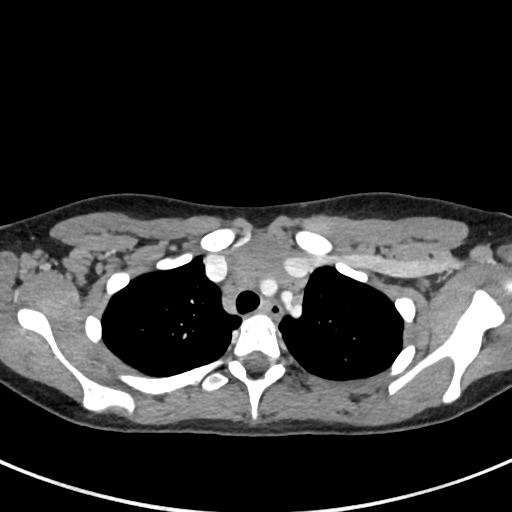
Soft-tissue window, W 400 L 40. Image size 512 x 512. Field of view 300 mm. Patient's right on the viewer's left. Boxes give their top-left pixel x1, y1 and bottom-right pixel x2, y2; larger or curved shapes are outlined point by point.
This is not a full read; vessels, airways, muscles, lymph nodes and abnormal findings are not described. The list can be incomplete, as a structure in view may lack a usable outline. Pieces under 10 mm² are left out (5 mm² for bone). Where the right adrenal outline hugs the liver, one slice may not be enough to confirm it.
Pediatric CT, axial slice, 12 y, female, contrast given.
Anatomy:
| Organ or tissue | Where |
|---|---|
| Right lung | outline [198, 257, 206, 277, 219, 289, 224, 311, 240, 319, 239, 325, 231, 331, 223, 353, 208, 363, 171, 375, 150, 375, 125, 362, 102, 337, 102, 317, 111, 298, 139, 276, 172, 270] |
| Thymus | outline [257, 233, 270, 234, 275, 237, 280, 246, 305, 254, 305, 256, 289, 256, 283, 260, 284, 270, 295, 280, 292, 285, 283, 285, 270, 277, 262, 278, 252, 285, 236, 283, 229, 278, 226, 253, 247, 243] |
| Spinal canal | outline [252, 353, 264, 355, 268, 360, 268, 367, 262, 371, 252, 371, 247, 369, 243, 365, 242, 360, 244, 357] |
| Esophagus | outline [269, 298, 274, 298, 278, 300, 284, 310, 280, 317, 277, 319, 274, 319, 261, 309, 264, 300] |
| Left lung | outline [325, 266, 382, 293, 400, 316, 401, 347, 392, 362, 381, 371, 350, 379, 322, 377, 307, 370, 288, 349, 280, 323, 287, 316, 298, 319, 302, 315, 304, 292, 310, 276] |
| Bones | outline [22, 309, 30, 309, 41, 313, 46, 318, 54, 341, 64, 358, 89, 380, 101, 386, 126, 393, 133, 402, 133, 409, 130, 411, 126, 407, 114, 404, 101, 409, 90, 409, 86, 407, 83, 402, 84, 389, 79, 380, 56, 356, 47, 340, 41, 334, 23, 327, 19, 322, 18, 312]; outline [89, 316, 93, 316, 96, 318, 99, 321, 101, 327, 100, 337, 95, 342, 88, 337, 85, 330, 85, 323]; outline [117, 273, 126, 273, 129, 277, 129, 280, 123, 287, 112, 293, 108, 293, 108, 280, 114, 274]; outline [215, 362, 220, 363, 208, 371, 199, 380, 173, 389, 171, 391, 165, 391, 161, 393, 148, 393, 142, 391, 130, 385, 121, 377, 134, 376, 147, 379, 168, 378, 184, 372, 188, 372, 196, 368, 207, 366]; outline [185, 254, 190, 254, 191, 258, 189, 261, 181, 265, 170, 268, 160, 268, 157, 266, 157, 264, 162, 260, 173, 260]; outline [219, 229, 227, 229, 233, 233, 233, 239, 231, 242, 224, 248, 217, 251, 210, 251, 205, 249, 201, 244, 202, 239, 209, 233]; outline [211, 374, 219, 374, 226, 378, 227, 381, 215, 389, 207, 390, 202, 386, 202, 384]; outline [232, 361, 238, 361, 240, 363, 245, 370, 245, 376, 251, 381, 263, 379, 266, 372, 273, 365, 280, 364, 284, 369, 284, 372, 280, 377, 262, 390, 257, 401, 255, 417, 252, 415, 250, 396, 247, 385, 230, 371, 229, 363]; outline [257, 315, 266, 316, 274, 326, 275, 338, 279, 350, 279, 354, 275, 358, 259, 349, 254, 349, 243, 355, 238, 355, 235, 353, 235, 348, 240, 336, 243, 322]; outline [303, 231, 316, 233, 325, 238, 330, 243, 330, 250, 322, 255, 319, 260, 315, 254, 307, 251, 301, 247, 297, 242, 297, 234]; outline [338, 262, 344, 263, 356, 271, 363, 272, 367, 276, 367, 279, 365, 281, 361, 281, 340, 272, 336, 268, 336, 264]; outline [478, 290, 485, 292, 495, 302, 504, 319, 500, 324, 489, 327, 482, 333, 478, 352, 460, 377, 459, 395, 449, 401, 443, 400, 455, 368, 454, 361, 448, 355, 422, 368, 391, 394, 389, 386, 393, 382, 414, 368, 449, 338]; outline [411, 345, 414, 348, 414, 354, 410, 362, 399, 373, 393, 374, 392, 366, 395, 360, 405, 348]; outline [401, 298, 410, 299, 413, 303, 415, 310, 411, 321, 407, 321, 402, 316, 395, 305, 396, 300] |
| Skin surface | outline [361, 192, 423, 196, 510, 214, 509, 391, 454, 419, 418, 429, 373, 435, 239, 437, 93, 429, 62, 419, 1, 386, 1, 224, 85, 198, 118, 193, 152, 194, 223, 206, 264, 206] |